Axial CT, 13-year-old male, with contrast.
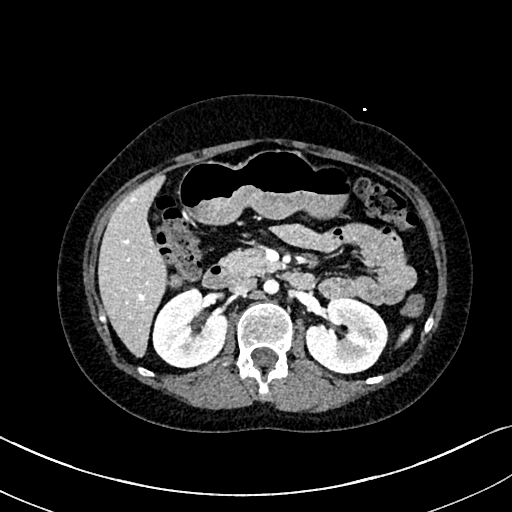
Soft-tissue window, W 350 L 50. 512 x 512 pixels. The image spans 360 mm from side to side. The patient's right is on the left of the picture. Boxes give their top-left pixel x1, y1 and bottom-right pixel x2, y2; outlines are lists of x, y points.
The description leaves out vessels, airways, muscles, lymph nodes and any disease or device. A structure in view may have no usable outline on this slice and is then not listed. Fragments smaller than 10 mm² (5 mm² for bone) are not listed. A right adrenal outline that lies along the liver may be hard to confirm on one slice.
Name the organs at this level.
Spinal canal, liver, spleen, stomach, pancreas, duodenum, small intestine, large intestine, right kidney and left kidney.
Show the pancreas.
At x1=219 y1=248 x2=281 y2=271.
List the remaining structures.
Spinal canal: x1=252 y1=347 x2=276 y2=367
Liver: outline [157, 175, 163, 175, 164, 180, 151, 200, 145, 221, 165, 266, 166, 283, 151, 318, 145, 351, 137, 356, 121, 340, 104, 307, 99, 285, 99, 257, 106, 228, 117, 207]
Spleen: x1=396 y1=324 x2=412 y2=347
Stomach: outline [264, 149, 296, 151, 317, 168, 325, 164, 341, 167, 351, 182, 344, 210, 330, 220, 312, 219, 300, 210, 282, 219, 269, 219, 247, 206, 232, 222, 224, 225, 202, 223, 184, 211, 178, 199, 178, 184, 190, 166, 199, 161, 237, 165]
Duodenum: outline [214, 264, 220, 265, 228, 273, 240, 272, 255, 268, 261, 270, 263, 272, 263, 275, 247, 276, 230, 285, 218, 289, 209, 288, 202, 284, 202, 277, 205, 271]
Small intestine: outline [293, 222, 300, 222, 320, 234, 332, 227, 354, 222, 363, 222, 377, 229, 389, 224, 401, 240, 407, 265, 416, 271, 416, 281, 399, 301, 392, 304, 373, 304, 355, 295, 328, 298, 315, 287, 293, 288, 281, 277, 285, 272, 307, 273, 318, 281, 332, 277, 357, 279, 365, 274, 376, 276, 353, 243, 323, 252, 287, 243, 269, 229]
Large intestine: outline [163, 193, 170, 194, 176, 200, 193, 234, 200, 240, 198, 246, 204, 253, 202, 259, 203, 271, 200, 279, 195, 282, 186, 281, 177, 288, 168, 285, 168, 268, 154, 238, 154, 232, 162, 221, 161, 215, 154, 208, 154, 201]; outline [359, 177, 370, 178, 400, 194, 405, 199, 407, 205, 418, 213, 420, 224, 417, 227, 403, 232, 396, 229, 387, 221, 370, 218, 366, 214, 362, 203, 353, 193, 353, 185]; x1=400 y1=293 x2=425 y2=317
Right kidney: outline [191, 290, 199, 291, 202, 298, 201, 306, 188, 318, 192, 331, 198, 334, 208, 314, 215, 311, 225, 316, 226, 332, 221, 349, 211, 359, 194, 366, 176, 366, 165, 361, 157, 353, 152, 333, 162, 308, 177, 295]
Left kidney: outline [336, 298, 349, 298, 370, 307, 379, 315, 387, 331, 385, 343, 376, 360, 360, 371, 351, 373, 334, 371, 320, 363, 311, 354, 307, 345, 306, 333, 311, 326, 325, 329, 337, 340, 347, 335, 348, 327, 333, 320, 327, 312, 330, 302]
Bones: x1=139 y1=368 x2=152 y2=375; outline [258, 304, 273, 304, 281, 308, 289, 317, 291, 323, 290, 345, 285, 352, 287, 374, 284, 377, 268, 380, 269, 373, 275, 369, 279, 359, 278, 354, 272, 348, 263, 345, 255, 347, 250, 353, 253, 366, 259, 372, 260, 380, 267, 387, 267, 391, 264, 393, 260, 392, 260, 383, 254, 377, 241, 376, 237, 364, 240, 355, 238, 324, 244, 313]; x1=367 y1=376 x2=381 y2=383; x1=425 y1=319 x2=431 y2=330
Skin surface: outline [234, 94, 273, 94, 320, 100, 387, 131, 431, 169, 459, 211, 469, 240, 473, 270, 463, 335, 453, 357, 433, 384, 412, 404, 390, 417, 336, 431, 248, 429, 204, 433, 173, 429, 141, 419, 106, 397, 87, 378, 70, 350, 58, 309, 56, 274, 62, 238, 78, 201, 120, 151, 155, 121, 189, 104]